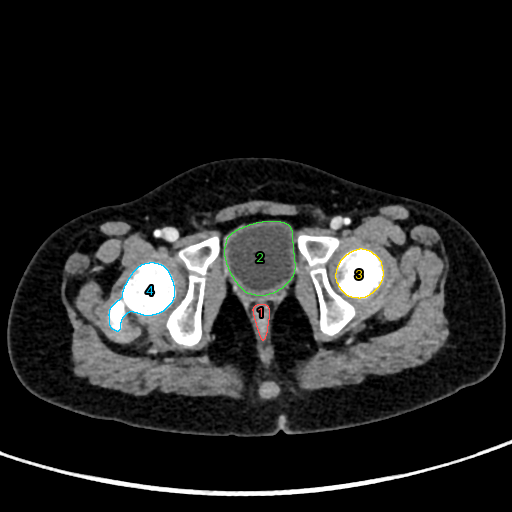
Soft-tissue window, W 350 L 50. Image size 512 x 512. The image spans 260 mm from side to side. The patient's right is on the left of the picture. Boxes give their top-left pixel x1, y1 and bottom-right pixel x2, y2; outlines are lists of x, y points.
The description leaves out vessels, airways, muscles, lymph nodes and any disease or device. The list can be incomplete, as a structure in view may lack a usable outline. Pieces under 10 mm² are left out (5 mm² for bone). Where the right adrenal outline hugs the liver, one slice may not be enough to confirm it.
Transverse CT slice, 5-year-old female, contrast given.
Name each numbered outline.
1: rectum
2: urinary bladder
3: left femoral head
4: right femoral head
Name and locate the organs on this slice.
- Urinary bladder: outline [262, 221, 280, 221, 290, 226, 295, 269, 291, 279, 282, 288, 266, 295, 255, 295, 245, 292, 234, 280, 226, 264, 224, 247, 227, 237, 232, 232]
- Rectum: outline [257, 304, 265, 304, 269, 308, 267, 332, 263, 340, 259, 335, 252, 310, 253, 307]
- Right femoral head: outline [149, 262, 161, 264, 168, 270, 174, 285, 172, 302, 163, 311, 152, 315, 143, 315, 130, 311, 122, 318, 120, 329, 118, 331, 112, 329, 109, 325, 108, 315, 110, 307, 122, 296, 124, 285, 132, 272, 141, 264]
- Left femoral head: outline [359, 248, 369, 250, 375, 254, 381, 261, 383, 270, 383, 276, 379, 286, 369, 295, 360, 298, 346, 295, 338, 286, 335, 278, 336, 269, 340, 260, 349, 252]
- Other bones: outline [213, 237, 218, 240, 219, 250, 216, 257, 206, 268, 208, 276, 203, 286, 200, 318, 201, 336, 193, 345, 184, 345, 173, 338, 167, 326, 169, 317, 185, 298, 190, 284, 190, 277, 193, 274, 193, 271, 181, 258, 180, 253, 190, 246]; outline [304, 235, 325, 236, 328, 238, 334, 238, 337, 240, 338, 244, 324, 262, 311, 265, 298, 246, 299, 237]; outline [319, 268, 322, 268, 325, 271, 331, 289, 347, 302, 354, 310, 353, 316, 336, 333, 332, 335, 323, 332, 320, 327, 320, 303, 311, 273, 313, 270]
- Skin surface: outline [239, 157, 281, 158, 307, 164, 359, 184, 424, 202, 457, 220, 473, 236, 488, 259, 507, 309, 507, 338, 493, 371, 470, 387, 392, 419, 327, 433, 265, 438, 180, 435, 89, 420, 56, 409, 32, 394, 12, 367, 6, 344, 6, 327, 16, 288, 40, 245, 59, 227, 86, 212, 131, 200, 195, 166]